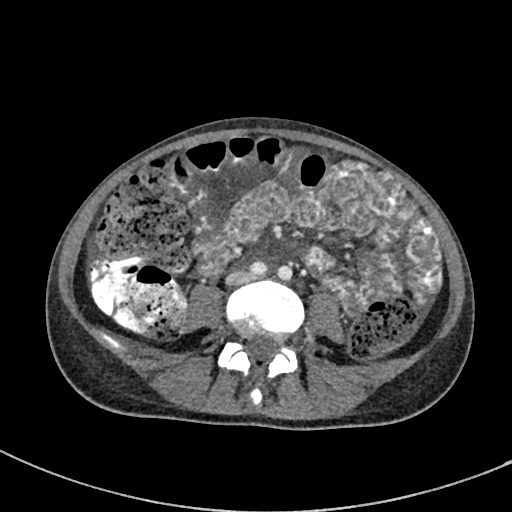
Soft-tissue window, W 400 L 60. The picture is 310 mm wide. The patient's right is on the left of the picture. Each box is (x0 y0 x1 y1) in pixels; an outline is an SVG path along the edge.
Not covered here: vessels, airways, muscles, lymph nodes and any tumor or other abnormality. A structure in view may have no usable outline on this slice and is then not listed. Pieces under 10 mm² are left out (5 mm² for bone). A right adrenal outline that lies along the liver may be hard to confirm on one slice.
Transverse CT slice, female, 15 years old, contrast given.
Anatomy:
The large bowel is at outline M155 157H163L166 161L167 193L184 203L191 219V229L185 240L192 261L185 271L174 276L187 300V321L181 336L170 343L146 337L112 320L92 298L87 277L88 241L102 207L125 178Z; outline M397 294L409 298L419 312L420 324L415 334L398 349L380 357L365 361L351 357L347 352V340L356 316L371 303Z. Small bowel at outline M244 135H274L289 146H309L331 152L363 162L399 182L427 218L441 248L442 280L430 309L425 313L411 297L395 293L371 301L349 317L342 310L339 298L313 278L296 251L317 244L353 276L357 271L356 255L363 250V244L344 230L315 231L290 222L270 223L253 243L236 245L220 275L208 279L188 278L194 263L190 245L192 217L188 206L167 189L168 162L174 154L194 144Z. Bone at (104 336 117 346); (218 342 249 374); outline M266 280L285 286L299 298L303 307V319L294 331H270L258 323L251 314L247 319L232 321L228 318L227 305L230 296L243 286Z; (249 320 253 327); (251 389 261 403); (268 348 297 377). Body surface (skin): outline M249 116L305 122L362 144L415 180L450 222L471 275L475 306L473 333L465 363L457 378L424 411L386 425L311 430L136 417L108 411L91 403L71 386L60 371L46 328V286L56 246L81 204L113 171L158 142L201 124Z.